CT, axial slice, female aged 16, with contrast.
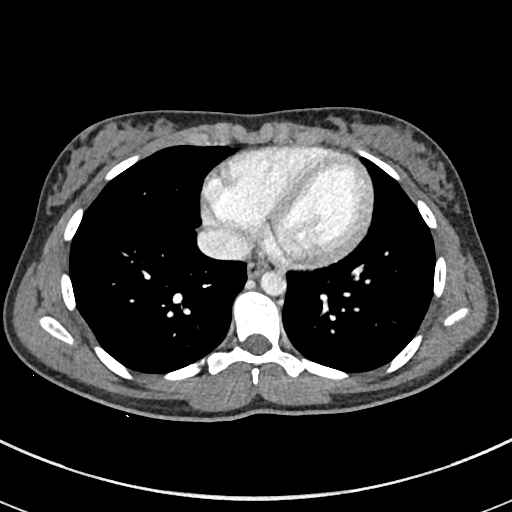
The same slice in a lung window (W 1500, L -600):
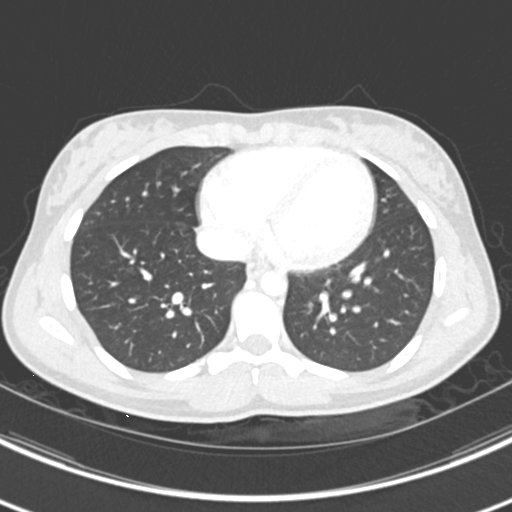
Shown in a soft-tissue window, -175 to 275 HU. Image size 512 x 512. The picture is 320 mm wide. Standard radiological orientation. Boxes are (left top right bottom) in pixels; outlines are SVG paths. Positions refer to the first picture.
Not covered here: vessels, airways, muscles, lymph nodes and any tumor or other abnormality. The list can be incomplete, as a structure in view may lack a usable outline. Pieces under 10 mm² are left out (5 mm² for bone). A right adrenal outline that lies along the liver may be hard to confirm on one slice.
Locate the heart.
Outline M274 145L337 150L356 159L367 171L373 192L369 227L360 242L340 260L314 269H285L269 261L243 232L209 229L203 225L201 191L208 175L234 154Z.
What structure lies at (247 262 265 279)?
Esophagus.
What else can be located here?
Right breast: outline M130 119L166 120L173 122L177 128L107 162L68 200L50 211L45 201L71 148L98 126Z
Right lung: outline M173 146H224L231 149L201 182L197 201L199 224L193 229L195 245L205 256L245 265V282L231 302V318L224 337L210 351L177 369L150 373L126 366L100 344L76 304L70 278V248L84 213L109 182L137 162Z with a hole M142 269L152 276L150 280L143 278Z with a hole M177 291L184 296L182 304L192 311L188 316L181 312L178 304L171 302Z
Vertebral canal: (244 334 268 355)
Left lung: outline M365 161L372 162L399 185L429 229L435 255L433 287L417 330L394 357L365 371H344L302 354L284 328L282 310L289 273L313 272L336 264L368 234L374 217L375 192Z with a hole M361 263L364 270L360 279L354 282L349 273Z with a hole M322 292L328 294L330 307V311L323 315L320 314L319 299Z
Left breast: outline M332 114H356L367 123L401 121L413 127L444 164L459 201V213L453 214L439 207L395 162L329 126L324 118Z
Bone: outline M43 317H49L54 319L69 334L72 338V342L68 343L47 331L40 323V320Z; (61 275 75 309); outline M79 209L82 211L81 219L75 232L71 238L67 240L64 238L65 228L70 218Z; outline M96 347L102 349L121 364L131 377L126 378L112 371L99 358L95 350Z; outline M133 156H137V159L131 165L113 177L109 179L106 178L108 172L114 166Z; outline M191 364H197L198 368V371L192 376L179 380H170L165 377L170 372L179 370Z; outline M250 291L266 296L275 305L280 322L277 344L282 352L300 361L305 359L338 370L346 376L332 379L319 376L304 368L293 377L276 362L245 361H234L212 374L207 360L214 353H229L237 346L255 356H260L272 348V343L261 333H252L243 340L238 337L234 306L239 296Z; (252 368 258 383); outline M359 150L364 151L386 163L394 170L398 178L397 179L393 177L373 161L361 155Z; outline M418 336H420L421 339L417 349L412 356L398 368L392 371H388L395 357L413 339Z; outline M418 201L423 202L433 214L436 221L435 227L429 226L423 218L418 208Z; (434 257 446 296); (444 308 467 325)
Body surface (skin): outline M327 106L376 110L412 124L443 151L461 180L493 277L498 317L488 339L455 370L417 393L356 411L317 415L258 413L226 421H176L129 413L78 395L39 375L15 353L1 328V302L32 228L46 176L61 152L81 132L113 116L149 110L260 114Z